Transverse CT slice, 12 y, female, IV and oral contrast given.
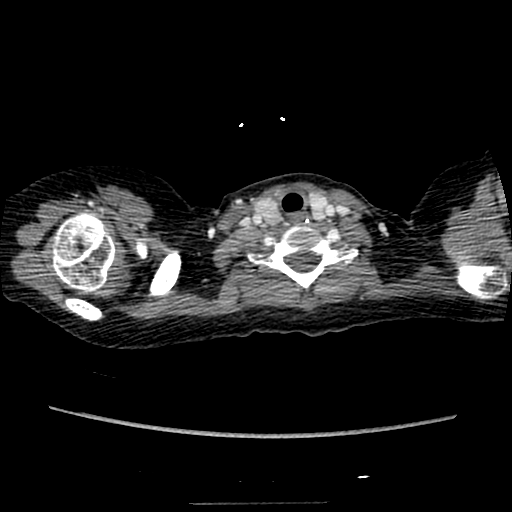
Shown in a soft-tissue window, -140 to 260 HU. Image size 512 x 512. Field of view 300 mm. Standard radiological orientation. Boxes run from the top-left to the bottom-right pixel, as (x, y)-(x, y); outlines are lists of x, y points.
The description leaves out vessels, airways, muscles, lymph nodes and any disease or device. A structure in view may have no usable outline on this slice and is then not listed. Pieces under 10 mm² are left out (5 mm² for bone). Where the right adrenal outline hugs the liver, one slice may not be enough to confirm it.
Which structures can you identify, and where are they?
[{"structure": "spinal canal", "location": ["(286, 252)-(319, 271)"]},
{"structure": "esophagus", "location": ["(289, 213)-(310, 225)"]},
{"structure": "bones", "location": ["outline (82, 214) (90, 214) (100, 221) (114, 247) (113, 260) (104, 281) (92, 290) (71, 287) (58, 275) (54, 267) (54, 241) (58, 231) (65, 222)", "(66, 299)-(100, 319)", "(137, 243)-(145, 256)", "(151, 253)-(179, 295)", "outline (284, 238) (292, 247) (295, 248) (295, 250) (285, 255) (283, 257) (283, 261) (291, 269) (301, 274) (312, 271) (321, 261) (322, 256) (313, 248) (319, 241) (323, 239) (327, 238) (329, 240) (328, 246) (332, 250) (339, 252) (341, 257) (348, 254) (352, 250) (355, 250) (356, 254) (349, 261) (345, 261) (341, 258) (334, 263) (326, 265) (307, 286) (303, 286) (280, 269) (259, 262) (266, 262) (274, 252) (278, 243)", "(460, 266)-(493, 296)"]},
{"structure": "skin surface", "location": ["outline (265, 138) (273, 143) (275, 160) (281, 168) (337, 180) (354, 188) (380, 208) (399, 214) (411, 210) (434, 179) (447, 168) (467, 160) (487, 159) (497, 173) (510, 211) (510, 300) (501, 315) (481, 323) (433, 318) (398, 319) (323, 335) (258, 332) (151, 349) (113, 349) (83, 341) (1, 293) (1, 211) (17, 192) (29, 184) (70, 168) (114, 164) (158, 176) (189, 202) (206, 206) (218, 202) (248, 180) (257, 147)"]}]